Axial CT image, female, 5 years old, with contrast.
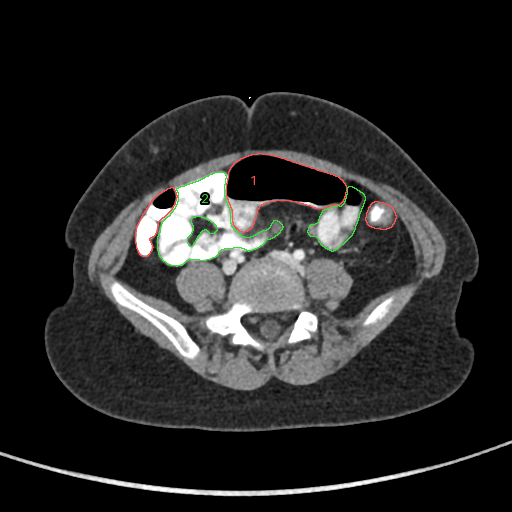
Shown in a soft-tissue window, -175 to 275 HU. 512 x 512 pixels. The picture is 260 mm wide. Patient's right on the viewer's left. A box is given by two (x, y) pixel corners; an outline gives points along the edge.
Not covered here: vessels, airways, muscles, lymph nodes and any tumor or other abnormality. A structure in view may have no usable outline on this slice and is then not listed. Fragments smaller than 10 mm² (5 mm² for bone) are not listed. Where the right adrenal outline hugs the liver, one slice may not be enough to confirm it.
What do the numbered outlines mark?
1: large intestine
2: small intestine
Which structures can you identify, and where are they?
| Organ or tissue | Where |
|---|---|
| Large intestine | outline (170, 187) (174, 188) (177, 195) (175, 204) (172, 209) (158, 222) (155, 235) (149, 239) (153, 247) (152, 250) (147, 256) (142, 256) (139, 254) (136, 248) (136, 226) (151, 200) (156, 195); outline (257, 153) (278, 156) (338, 176) (346, 185) (343, 201) (324, 208) (289, 200) (266, 202) (257, 210) (252, 227) (244, 232) (239, 231) (233, 225) (232, 210) (226, 196) (228, 171) (240, 158); outline (374, 201) (383, 202) (390, 205) (393, 208) (396, 218) (391, 227) (386, 229) (380, 229) (371, 227) (367, 224) (365, 220) (366, 212) (370, 204) |
| Small intestine | outline (220, 171) (226, 175) (224, 195) (230, 210) (230, 222) (236, 231) (249, 237) (267, 229) (273, 220) (279, 221) (282, 229) (249, 251) (240, 247) (225, 248) (210, 259) (189, 259) (177, 266) (167, 264) (158, 254) (157, 236) (162, 221) (177, 203) (176, 188) with a hole (196, 216) (209, 220) (217, 229) (213, 233) (202, 230) (190, 246) (187, 238) (193, 230) (191, 219); outline (348, 186) (352, 186) (362, 192) (365, 196) (365, 200) (352, 235) (337, 249) (331, 251) (322, 246) (315, 236) (310, 236) (307, 230) (310, 224) (314, 224) (318, 221) (322, 210) (337, 205) (340, 206) (344, 202) |
| Bones | outline (115, 283) (120, 285) (143, 303) (178, 322) (184, 328) (189, 338) (197, 346) (197, 353) (192, 358) (183, 355) (169, 338) (151, 321) (133, 309) (119, 303) (112, 293) (111, 287); outline (237, 303) (245, 304) (250, 307) (250, 310) (244, 313) (240, 317) (239, 321) (250, 337) (259, 344) (259, 347) (249, 343) (234, 343) (232, 340) (234, 336) (233, 333) (227, 333) (223, 335) (216, 331) (213, 331) (208, 327) (206, 323) (208, 319) (226, 314); outline (302, 312) (308, 312) (315, 316) (317, 321) (316, 328) (315, 330) (307, 331) (309, 337) (294, 342) (290, 342) (289, 339) (294, 328) (294, 324); (365, 298)-(391, 324) |
| Skin surface | outline (273, 92) (323, 98) (361, 115) (412, 158) (465, 220) (475, 241) (478, 259) (476, 270) (461, 295) (457, 312) (459, 327) (473, 354) (467, 377) (446, 399) (416, 415) (336, 427) (219, 433) (137, 425) (96, 411) (75, 397) (60, 381) (45, 347) (46, 322) (67, 295) (72, 281) (66, 228) (76, 204) (113, 154) (137, 131) (162, 114) (201, 98) (231, 96) (251, 99) |